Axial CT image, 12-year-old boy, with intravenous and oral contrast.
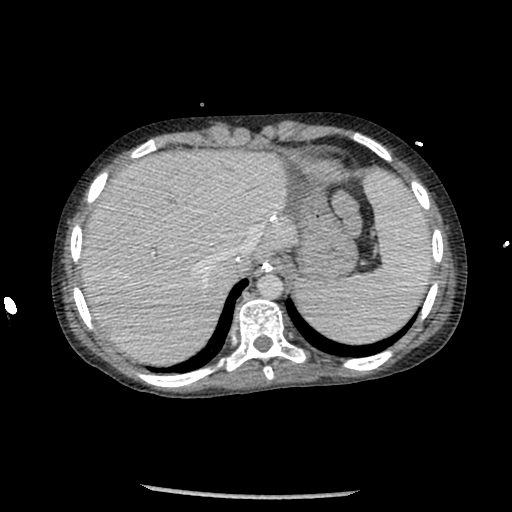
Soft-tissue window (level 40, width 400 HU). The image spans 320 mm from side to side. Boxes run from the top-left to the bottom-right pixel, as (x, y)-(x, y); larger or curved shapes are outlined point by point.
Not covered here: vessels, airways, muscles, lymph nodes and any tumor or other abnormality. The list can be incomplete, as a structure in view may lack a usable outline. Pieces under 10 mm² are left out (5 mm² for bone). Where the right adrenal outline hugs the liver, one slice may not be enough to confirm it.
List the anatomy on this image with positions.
| Label | Position |
|---|---|
| Liver | outline (175, 149) (261, 150) (277, 154) (288, 177) (281, 213) (292, 221) (298, 242) (289, 249) (259, 255) (249, 261) (249, 271) (230, 285) (213, 331) (196, 352) (168, 365) (147, 365) (115, 348) (96, 323) (84, 290) (82, 238) (92, 208) (115, 174) (140, 158) |
| Right lung | outline (243, 280) (246, 281) (246, 285) (235, 299) (233, 311) (231, 314) (231, 322) (220, 349) (215, 355) (200, 367) (187, 371) (174, 370) (173, 367) (185, 362) (205, 348) (218, 325) (220, 316) (230, 292) (239, 282) |
| Esophagus | (252, 256)-(286, 277) |
| Spinal canal | (253, 335)-(272, 351) |
| Left lung | outline (288, 301) (292, 303) (297, 313) (313, 330) (324, 338) (345, 346) (368, 346) (390, 338) (402, 330) (403, 333) (390, 345) (380, 351) (371, 353) (369, 355) (337, 355) (334, 353) (329, 353) (313, 345) (299, 331) (288, 313) |
| Heart | (289, 150)-(358, 183) |
| Spleen | outline (371, 166) (394, 173) (414, 196) (429, 231) (431, 272) (419, 305) (401, 328) (371, 343) (349, 344) (325, 336) (307, 322) (294, 302) (291, 285) (295, 279) (318, 282) (344, 280) (382, 267) (374, 210) (362, 182) (364, 169) |
| Stomach | outline (312, 187) (322, 187) (326, 190) (331, 212) (357, 248) (357, 263) (354, 269) (343, 277) (319, 279) (305, 273) (298, 265) (304, 226) (303, 203) |
| Large intestine | outline (337, 187) (350, 194) (359, 204) (361, 228) (356, 238) (349, 232) (334, 209) (332, 197) |
| Bones | (70, 226)-(81, 261); outline (75, 288) (77, 288) (83, 296) (90, 314) (89, 321) (91, 327) (89, 327) (85, 323) (77, 308) (73, 296); outline (104, 173) (107, 175) (102, 189) (92, 201) (88, 201) (88, 194) (91, 185) (100, 175); (132, 140)-(155, 157); outline (204, 369) (209, 369) (212, 371) (189, 384) (175, 387) (155, 385) (149, 383) (140, 376) (141, 374) (154, 376) (182, 375); outline (253, 300) (267, 300) (276, 305) (281, 313) (283, 327) (281, 334) (290, 345) (302, 351) (305, 356) (303, 361) (296, 362) (276, 355) (252, 357) (231, 370) (225, 367) (222, 369) (216, 368) (222, 358) (229, 358) (239, 348) (242, 342) (240, 310) (245, 304) with a hole (264, 333) (272, 339) (273, 345) (265, 353) (262, 353) (252, 343) (258, 335); (231, 338)-(237, 344); (264, 366)-(273, 379); outline (384, 352) (389, 352) (390, 356) (381, 364) (372, 369) (357, 370) (346, 367) (344, 365) (349, 360) (352, 359) (366, 358); outline (355, 134) (367, 138) (381, 146) (388, 153) (390, 159) (388, 160) (380, 156) (367, 145) (355, 139); outline (413, 182) (419, 184) (425, 190) (429, 202) (429, 206) (427, 208) (422, 206) (415, 196) (412, 189); outline (434, 284) (437, 285) (436, 295) (427, 315) (422, 318) (422, 308) (424, 302) (426, 300) (428, 292); (432, 230)-(442, 261) |
| Skin surface | outline (288, 112) (337, 112) (369, 120) (414, 147) (435, 173) (457, 214) (467, 260) (463, 308) (448, 340) (421, 363) (376, 379) (192, 399) (133, 389) (85, 361) (68, 342) (58, 321) (52, 297) (51, 269) (62, 210) (88, 167) (120, 137) (153, 122) (191, 116) |